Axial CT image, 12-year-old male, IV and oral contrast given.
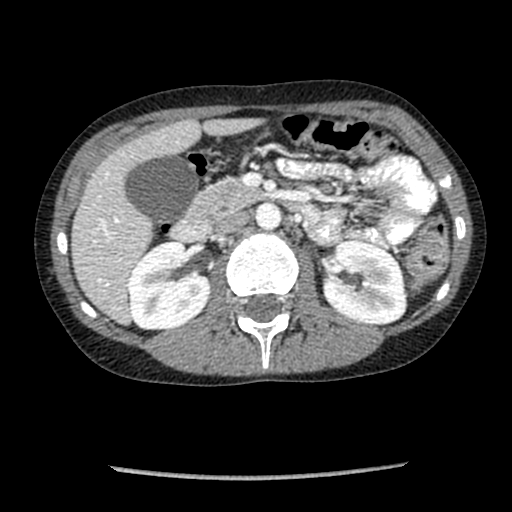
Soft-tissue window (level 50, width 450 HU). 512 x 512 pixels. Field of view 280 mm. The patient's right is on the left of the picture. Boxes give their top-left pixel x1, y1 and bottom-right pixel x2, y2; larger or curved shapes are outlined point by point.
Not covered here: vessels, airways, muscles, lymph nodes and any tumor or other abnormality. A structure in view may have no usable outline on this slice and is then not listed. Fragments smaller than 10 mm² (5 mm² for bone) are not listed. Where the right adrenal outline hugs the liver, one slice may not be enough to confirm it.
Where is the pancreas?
At x1=188 y1=180 x2=261 y2=219.
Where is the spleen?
At x1=410 y1=277 x2=423 y2=291.
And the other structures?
Liver: outline [189, 119, 199, 124, 220, 119, 261, 119, 263, 122, 230, 134, 204, 131, 180, 151, 143, 157, 125, 169, 120, 179, 121, 193, 128, 205, 152, 224, 149, 244, 127, 277, 125, 298, 130, 323, 126, 325, 104, 313, 80, 286, 71, 253, 74, 219, 88, 182, 104, 160, 139, 138]
Gallbladder: outline [160, 155, 175, 156, 187, 162, 193, 168, 197, 182, 195, 194, 185, 213, 167, 222, 156, 222, 143, 216, 128, 201, 123, 188, 124, 176, 133, 165]
Right kidney: outline [170, 241, 181, 242, 187, 252, 182, 264, 172, 272, 172, 279, 178, 282, 191, 276, 204, 276, 209, 281, 207, 300, 196, 315, 175, 327, 141, 327, 134, 321, 131, 313, 128, 291, 131, 273, 148, 252]
Large intestine: x1=159 y1=224 x2=172 y2=235; x1=186 y1=142 x2=211 y2=177; outline [285, 113, 296, 113, 309, 120, 328, 115, 358, 118, 387, 131, 399, 143, 401, 150, 379, 157, 358, 155, 352, 158, 331, 149, 320, 149, 308, 141, 292, 140, 286, 136, 280, 125, 280, 117]; x1=407 y1=217 x2=449 y2=280
Duodenum: x1=169 y1=219 x2=211 y2=242; x1=290 y1=202 x2=320 y2=222
Spinal canal: x1=246 y1=296 x2=279 y2=321
Small intestine: outline [395, 154, 415, 158, 423, 173, 435, 184, 437, 196, 422, 225, 394, 248, 358, 238, 343, 238, 329, 247, 312, 241, 304, 227, 315, 226, 327, 209, 342, 208, 349, 220, 357, 216, 351, 199, 351, 193, 357, 187, 336, 177, 294, 179, 280, 172, 276, 161, 284, 158, 336, 162, 354, 170]
Left kidney: outline [348, 240, 376, 246, 397, 263, 406, 305, 396, 320, 383, 324, 367, 323, 342, 314, 329, 303, 323, 291, 323, 280, 326, 276, 335, 276, 344, 282, 347, 280, 347, 275, 334, 264, 334, 251, 338, 243]
Skeleton: x1=57 y1=232 x2=66 y2=253; x1=81 y1=302 x2=95 y2=317; outline [263, 233, 277, 236, 292, 251, 298, 266, 295, 281, 283, 295, 268, 292, 239, 296, 231, 289, 227, 277, 231, 267, 232, 252, 245, 238]; outline [283, 313, 286, 313, 288, 315, 288, 324, 283, 330, 279, 331, 272, 337, 269, 346, 270, 353, 268, 358, 268, 365, 265, 368, 262, 365, 262, 348, 259, 340, 253, 334, 244, 331, 240, 327, 238, 323, 238, 318, 239, 316, 248, 317, 259, 323, 267, 323, 270, 322, 277, 315]; x1=437 y1=283 x2=448 y2=299; x1=439 y1=175 x2=450 y2=187; x1=455 y1=217 x2=465 y2=238
Outer skin contour: outline [314, 79, 363, 82, 401, 96, 436, 128, 469, 171, 485, 218, 485, 254, 469, 297, 444, 335, 424, 354, 405, 365, 332, 381, 175, 385, 123, 377, 93, 362, 68, 335, 46, 299, 34, 253, 34, 230, 40, 199, 54, 167, 68, 146, 101, 115, 151, 93, 197, 85, 271, 84]